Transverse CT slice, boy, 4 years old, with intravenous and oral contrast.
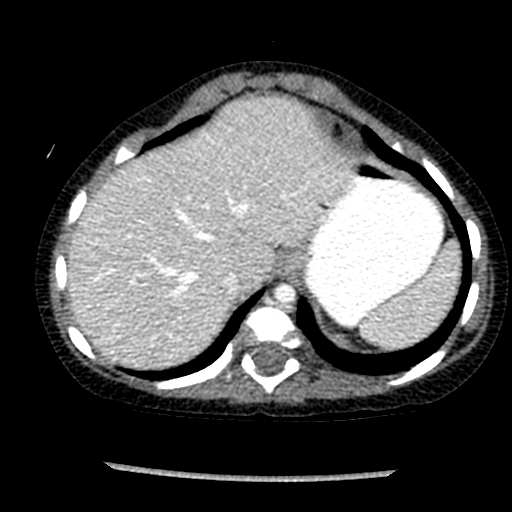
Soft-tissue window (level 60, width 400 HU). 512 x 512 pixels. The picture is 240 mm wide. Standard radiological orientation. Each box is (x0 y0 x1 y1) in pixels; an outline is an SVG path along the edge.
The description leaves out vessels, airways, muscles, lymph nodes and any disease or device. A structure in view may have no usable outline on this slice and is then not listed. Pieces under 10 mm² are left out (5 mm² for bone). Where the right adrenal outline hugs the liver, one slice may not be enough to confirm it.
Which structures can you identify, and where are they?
- Spinal canal: (256 345 283 373)
- Right lung: outline M252 299L253 300L251 304L243 314L241 320L237 325V328L226 341L221 352L206 365L202 366L198 362V359L204 353L207 352L218 340L235 313Z
- Left lung: outline M366 128L391 149L420 166L439 187L465 226L470 254L469 285L457 319L446 338L434 351L416 363L381 374L343 369L321 356L298 324L300 300L306 301L317 328L336 348L360 355L399 352L429 338L448 317L462 285L464 256L450 215L440 199L408 171L381 158L369 145L364 134Z
- Esophagus: (275 248 304 277)
- Liver: outline M254 96L289 97L306 105L321 132L348 153L351 168L348 180L324 210L307 245L281 244L273 249L269 273L235 300L204 348L186 359L164 366L138 368L112 363L97 352L85 335L70 294L69 255L82 216L100 188L120 169L201 130L229 104Z
- Spleen: outline M452 237L459 242V277L454 296L437 325L423 338L409 345L380 347L367 342L361 335L360 323L384 303L420 282L431 271L443 247Z
- Stomach: outline M360 162L380 168L424 193L441 212L443 235L421 277L373 307L354 326L348 327L335 320L305 288L304 275L316 232L348 186Z
- Left kidney: (332 333 355 348)
- Bones: (55 256 67 288); (68 327 94 358); (69 191 86 222); (116 147 133 163); outline M230 343L232 345L231 357L225 366L214 377L208 378L194 384L175 388L167 389L159 388L157 386L161 382L187 376L206 368L223 354Z; outline M246 354L251 358L255 366L254 371L262 377H272L281 373L285 369L286 362L291 358L297 361L298 368L296 371L291 373L276 384L272 390L268 392L243 368L242 360Z; outline M264 307L277 308L288 317L294 328L292 330H289L283 336L281 341L287 342L291 339L297 338L299 343L296 346L288 347L282 345L280 341H261L257 338L253 329L246 323V321L253 312Z; outline M439 351H442L444 354L441 359L431 369L417 377L402 383H390L403 377L406 373L418 364Z; (392 143 401 151); outline M424 159L431 163L445 178L451 188L453 195L452 198L442 189L431 176L423 163Z; (462 283 478 323); (466 220 480 258)
- Skin surface: outline M253 60L303 62L349 79L423 128L465 169L485 196L510 254V301L487 356L475 372L448 395L420 405L310 417L236 419L176 416L91 393L71 376L56 354L38 310L35 262L44 225L69 177L116 126L134 113L205 72Z